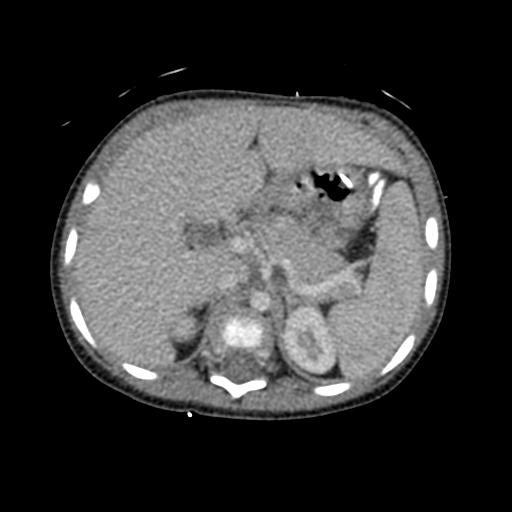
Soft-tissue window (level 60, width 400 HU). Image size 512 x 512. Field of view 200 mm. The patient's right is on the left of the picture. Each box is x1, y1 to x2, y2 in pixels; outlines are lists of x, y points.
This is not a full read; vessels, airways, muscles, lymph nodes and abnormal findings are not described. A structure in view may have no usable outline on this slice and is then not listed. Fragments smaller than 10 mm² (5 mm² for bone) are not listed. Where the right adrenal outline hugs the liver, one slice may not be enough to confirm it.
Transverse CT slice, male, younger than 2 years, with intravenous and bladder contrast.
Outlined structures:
| Label | Position |
|---|---|
| Liver | outline [237, 105, 291, 106, 331, 114, 382, 142, 400, 159, 407, 173, 404, 176, 381, 167, 344, 161, 275, 171, 267, 177, 263, 188, 230, 216, 211, 221, 199, 217, 184, 220, 179, 227, 179, 238, 186, 250, 241, 254, 246, 259, 246, 272, 223, 272, 210, 291, 171, 322, 167, 335, 176, 358, 169, 365, 144, 367, 119, 359, 100, 343, 86, 323, 74, 277, 80, 235, 104, 179, 122, 151, 145, 132, 176, 120] |
| Right kidney | x1=170 y1=314 x2=196 y2=343 |
| Gallbladder | x1=181 y1=220 x2=216 y2=251 |
| Right adrenal gland | x1=195 y1=292 x2=218 y2=330 |
| Spinal canal | x1=219 y1=349 x2=258 y2=383 |
| Duodenum | x1=241 y1=192 x2=267 y2=214 |
| Pancreas | outline [268, 213, 289, 214, 299, 219, 330, 249, 349, 263, 318, 283, 313, 285, 302, 283, 287, 258, 270, 257, 265, 252, 250, 223, 249, 219, 254, 214] |
| Stomach | outline [333, 163, 357, 166, 363, 172, 370, 192, 369, 209, 361, 227, 339, 250, 330, 247, 297, 216, 285, 211, 269, 210, 265, 196, 268, 181, 278, 174] |
| Left adrenal gland | x1=280 y1=283 x2=300 y2=311 |
| Left kidney | outline [305, 305, 313, 306, 321, 312, 335, 347, 337, 354, 335, 364, 325, 373, 314, 374, 306, 371, 296, 364, 284, 349, 283, 333, 286, 320, 296, 308] |
| Spleen | outline [397, 180, 409, 186, 419, 220, 423, 256, 421, 301, 409, 332, 383, 364, 368, 375, 350, 377, 340, 368, 327, 314, 334, 304, 361, 297, 374, 252, 380, 202, 386, 190] |
| Large intestine | x1=363 y1=167 x2=387 y2=217 |
| Bones | x1=65 y1=229 x2=77 y2=263; outline [72, 300, 77, 304, 86, 327, 94, 341, 94, 344, 92, 344, 86, 339, 76, 325, 70, 310]; x1=83 y1=184 x2=99 y2=203; x1=123 y1=363 x2=156 y2=379; x1=210 y1=375 x2=265 y2=397; x1=224 y1=319 x2=261 y2=345; x1=315 y1=383 x2=349 y2=395; outline [411, 335, 414, 337, 414, 339, 410, 350, 400, 362, 383, 373, 383, 369, 392, 359, 404, 341]; x1=425 y1=217 x2=437 y2=247; x1=425 y1=270 x2=436 y2=304 |
| Skin surface | outline [190, 89, 353, 97, 389, 109, 417, 135, 436, 172, 446, 206, 450, 275, 444, 309, 430, 343, 406, 377, 389, 392, 347, 410, 308, 418, 246, 420, 206, 416, 166, 410, 130, 398, 98, 380, 73, 353, 59, 323, 50, 274, 53, 236, 65, 196, 85, 160, 118, 121, 150, 99] |